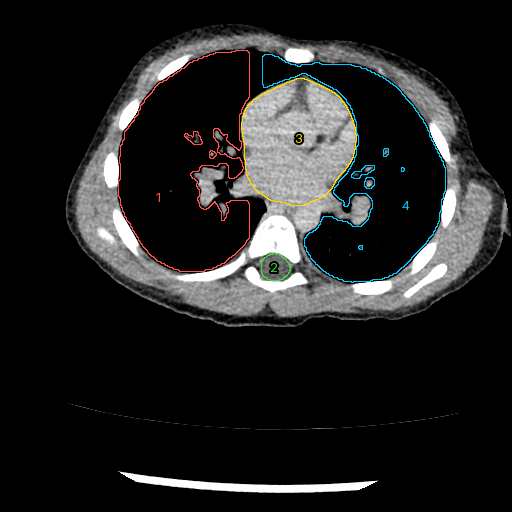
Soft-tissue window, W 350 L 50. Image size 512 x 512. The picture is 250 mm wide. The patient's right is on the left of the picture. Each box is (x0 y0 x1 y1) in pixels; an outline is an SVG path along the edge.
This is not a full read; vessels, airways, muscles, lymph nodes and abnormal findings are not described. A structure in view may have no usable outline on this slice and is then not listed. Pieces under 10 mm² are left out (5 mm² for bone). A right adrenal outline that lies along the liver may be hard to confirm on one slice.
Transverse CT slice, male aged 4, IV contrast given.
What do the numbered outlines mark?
1: right lung
2: vertebral canal
3: heart
4: left lung
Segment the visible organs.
| Organ or tissue | Where |
|---|---|
| Vertebral canal | (261 253 290 280) |
| Right lung | outline M235 50L249 52V97L239 115L241 147L238 150L230 144L226 140L227 135L217 128L213 130V136L218 142L217 151L232 158L239 157L243 169L236 177L229 178L228 166L220 163L217 166L202 165L190 174L197 181L199 205L205 209L215 201L222 220L228 211L226 202L248 201L249 238L234 255L212 269L179 271L151 256L124 216L118 196L120 145L124 131L140 105L159 82L193 60L215 52Z with a hole M194 131L200 137V144H194L184 135L192 137Z |
| Left lung | outline M264 54L278 56L298 66L319 62L366 68L395 85L423 119L445 167V191L433 234L396 273L370 281H343L323 271L310 258L304 238L318 226L323 216L360 226L372 207V201L365 193H354L347 206L333 193L356 154V122L350 106L335 89L305 73L263 87Z with a hole M366 165L374 168L358 178L351 176Z |
| Heart | outline M296 78L310 80L338 95L351 115L356 134L353 157L332 188L324 196L304 205L270 200L253 187L246 175L241 129L244 110L253 99Z |
| Esophagus | (266 201 287 214) |
| Bone | (99 229 113 241); (103 153 118 187); outline M116 209L119 211L125 220L137 242V254H135L122 241L117 232L113 222V212Z; (119 100 138 129); (157 56 188 79); outline M242 254H244L243 262L231 273L222 277H218L207 281H188L179 279L177 277L216 270L236 261Z; outline M249 267H253L257 271L259 278L263 281L282 282L295 273L301 274L306 281L301 284L293 285L283 289H277L271 292L252 283L248 279L245 271Z; (249 215 299 262); (286 48 312 62); (353 281 391 294); outline M441 263L445 264L447 267L445 273L442 276L426 283L409 297H406L404 295L406 291L414 286L425 277L433 268Z; (411 242 436 273); (430 123 450 161); (442 189 456 226) |
| Body surface (skin) | outline M229 23L258 26L296 38L347 40L376 46L417 64L437 78L457 102L475 151L499 185L510 210V233L491 261L462 287L413 315L395 319L318 318L291 326H229L191 317L137 295L104 272L81 248L66 216L70 184L102 118L131 70L153 47L193 28Z |